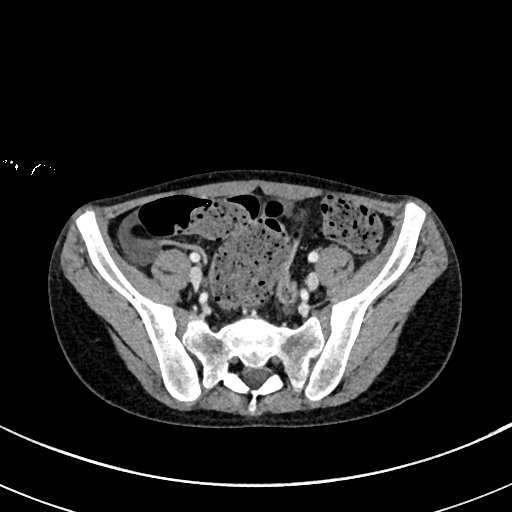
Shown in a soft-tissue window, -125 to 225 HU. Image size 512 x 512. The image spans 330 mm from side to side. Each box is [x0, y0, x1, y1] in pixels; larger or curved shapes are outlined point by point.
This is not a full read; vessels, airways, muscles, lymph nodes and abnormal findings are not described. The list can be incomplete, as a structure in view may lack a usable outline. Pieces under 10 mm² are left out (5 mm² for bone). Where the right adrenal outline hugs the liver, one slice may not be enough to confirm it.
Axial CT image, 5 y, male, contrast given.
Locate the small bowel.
At [137, 239, 154, 248].
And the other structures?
Large bowel: outline 241,193 251,193 261,202 285,200 292,203 295,212 300,209 308,212 289,269 289,276 298,287 297,298 292,304 283,304 272,294 260,307 241,306 232,311 221,308 212,296 208,279 212,256 221,243 198,234 178,234 167,238 200,246 207,258 205,264 197,251 176,245 160,245 160,238 146,232 136,216 141,204 169,194 216,198; outline 328,193 364,204 377,214 383,225 383,234 378,246 373,251 356,253 344,244 328,239 323,235 322,214 319,203
Bone: outline 87,211 93,212 110,257 132,287 154,303 171,308 176,323 174,334 195,369 200,393 194,399 180,400 170,393 139,312 92,263 76,223; outline 409,203 425,213 413,255 405,269 366,308 343,373 328,393 319,399 310,399 306,395 321,351 309,358 305,380 300,387 292,383 276,353 258,367 246,364 238,355 227,360 226,371 234,374 248,388 245,392 234,391 222,379 208,387 203,384 204,365 188,341 182,340 190,322 200,320 217,333 226,326 250,318 290,330 296,330 310,318 315,318 325,345 332,331 333,306 361,293 383,269 398,240; outline 274,375 276,375 281,381 281,386 274,391 266,394 258,393 255,396 254,404 251,403 254,397 252,392 254,390 259,389 269,378
Body surface (skin): outline 231,168 269,168 310,174 376,192 410,195 433,210 447,231 457,256 462,305 453,351 441,373 426,389 391,409 342,423 219,429 173,425 128,413 99,398 77,377 58,343 48,301 50,258 68,219 80,207 94,200 194,174